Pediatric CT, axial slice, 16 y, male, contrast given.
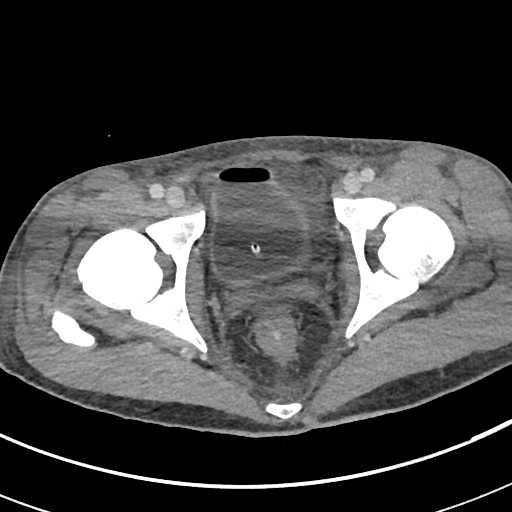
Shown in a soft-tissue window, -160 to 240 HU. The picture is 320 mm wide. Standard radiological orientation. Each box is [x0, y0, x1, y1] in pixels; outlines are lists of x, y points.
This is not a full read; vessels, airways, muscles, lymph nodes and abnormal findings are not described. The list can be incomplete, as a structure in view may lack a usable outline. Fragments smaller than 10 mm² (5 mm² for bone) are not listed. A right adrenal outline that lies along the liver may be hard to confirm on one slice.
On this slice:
Right femoral head: outline 56,311 72,318 80,330 94,338 93,343 87,346 83,346 65,341 52,327 52,320 54,317 54,313; outline 117,230 128,230 145,237 155,248 153,261 161,271 160,284 153,296 145,303 127,309 115,309 97,300 85,291 84,281 78,277 79,265 89,249 101,237
Urinary bladder: outline 239,163 268,166 273,178 294,196 306,224 309,258 296,271 235,287 221,280 212,269 210,252 214,216 211,192 215,174
Rectum: [252, 309, 298, 363]
Left femoral head: outline 412,207 427,210 437,216 446,226 453,243 451,252 442,266 434,274 420,281 409,281 395,275 385,267 379,256 379,249 385,239 383,227 386,221 396,212
Other bones: outline 201,210 204,212 204,228 189,251 184,293 189,318 205,344 204,352 169,330 138,320 131,314 133,308 145,304 175,285 176,263 172,255 167,254 159,246 147,233 146,228 172,217 190,215; [266, 403, 300, 418]; outline 370,197 391,202 395,205 395,209 385,214 374,228 365,231 363,254 369,269 372,273 381,269 394,278 396,276 409,282 416,282 418,286 414,292 380,310 347,337 346,331 359,301 360,274 351,234 338,220 333,201 334,198
Skin surface: outline 287,135 386,138 444,144 476,154 510,177 510,368 413,409 300,435 262,439 165,427 117,417 69,403 1,371 1,258 30,211 50,189 72,176 107,164 213,142